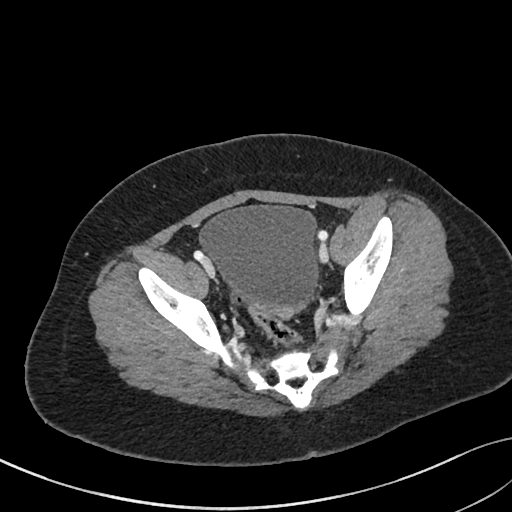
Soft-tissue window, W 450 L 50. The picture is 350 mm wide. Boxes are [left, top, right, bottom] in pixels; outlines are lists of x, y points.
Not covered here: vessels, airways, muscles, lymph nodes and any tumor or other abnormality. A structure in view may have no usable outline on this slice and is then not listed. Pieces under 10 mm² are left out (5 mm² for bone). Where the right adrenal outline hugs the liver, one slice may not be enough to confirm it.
Axial CT, girl, 10 years old, contrast given.
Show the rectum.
Outline 248,308 260,310 275,317 297,332 301,336 300,339 297,342 290,345 282,345 277,343 271,339 263,330 250,314 247,309; 4.3 cm².
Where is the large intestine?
At [230, 290, 248, 306].
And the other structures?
Urinary bladder: outline 251,205 294,206 308,211 315,219 312,247 317,262 317,284 307,301 277,307 254,304 224,278 199,244 198,236 207,220 226,210; 45.3 cm²
Uterus and cervix: outline 288,308 299,309 294,315 287,319 281,319 265,310; 1.2 cm²
Bones: outline 142,268 150,269 170,287 198,299 205,306 216,327 220,341 229,355 231,366 219,354 215,352 207,353 204,347 197,344 154,307 139,280 139,271; outline 233,339 235,340 235,347 240,356 239,357 234,351 234,347 230,344; outline 333,351 337,356 334,365 337,372 321,379 317,383 311,391 309,403 303,407 295,406 286,395 275,389 268,387 256,389 256,384 248,375 249,371 255,371 269,386 275,386 280,381 280,377 277,370 271,365 274,360 295,352 308,353 309,357 306,363 308,369 312,373 319,373 325,369 328,357 with a hole 296,377 305,377 307,379 299,388 293,388 285,382 288,379; outline 383,217 388,218 391,222 392,245 390,258 370,302 361,312 354,315 345,300 344,271 366,246 378,222
Skin surface: outline 277,133 318,136 393,154 424,171 492,228 511,252 510,382 407,423 349,451 269,467 223,469 153,463 116,455 49,425 35,410 26,390 26,352 52,292 66,246 82,219 122,180 161,158 243,136